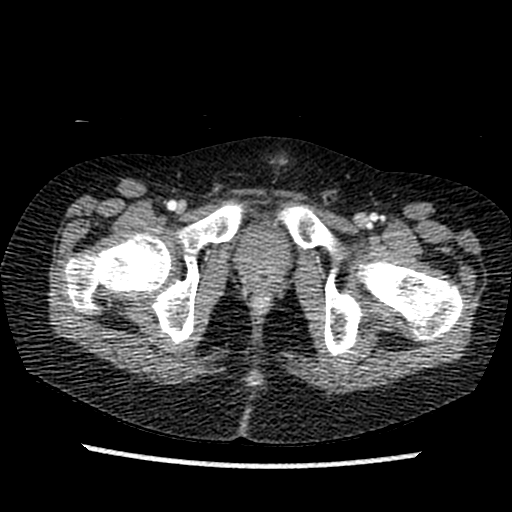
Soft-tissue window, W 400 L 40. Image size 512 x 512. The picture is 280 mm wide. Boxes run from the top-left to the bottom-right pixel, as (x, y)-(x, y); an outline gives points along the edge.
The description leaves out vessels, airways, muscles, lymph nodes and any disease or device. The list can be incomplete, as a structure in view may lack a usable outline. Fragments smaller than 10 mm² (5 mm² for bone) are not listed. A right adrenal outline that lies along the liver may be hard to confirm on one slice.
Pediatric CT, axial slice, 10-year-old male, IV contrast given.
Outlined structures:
- Upper right femur: outline (138, 236) (154, 238) (167, 250) (169, 267) (164, 280) (155, 287) (139, 290) (117, 290) (99, 283) (90, 296) (93, 308) (86, 312) (75, 307) (68, 293) (65, 276) (71, 258) (78, 253) (103, 252)
- Bladder: outline (258, 223) (267, 223) (277, 227) (286, 237) (291, 251) (291, 263) (287, 273) (280, 281) (268, 286) (255, 286) (248, 283) (239, 275) (233, 265) (233, 253) (240, 236) (247, 228)
- Rectum: (250, 291)-(270, 322)
- Upper left femur: outline (372, 264) (392, 264) (452, 284) (457, 289) (462, 304) (455, 323) (437, 337) (423, 340) (417, 338) (407, 319) (376, 296) (362, 279) (360, 269)
- Remaining bones: outline (228, 205) (239, 208) (236, 230) (228, 240) (208, 241) (194, 254) (199, 277) (194, 296) (193, 330) (186, 339) (176, 343) (160, 327) (160, 321) (152, 305) (158, 300) (157, 297) (161, 291) (165, 291) (176, 280) (182, 282) (187, 277) (188, 267) (184, 256) (188, 254) (179, 231) (191, 224) (197, 224); outline (293, 207) (303, 207) (308, 209) (323, 224) (333, 239) (333, 251) (327, 246) (321, 244) (304, 248) (295, 241) (286, 221) (281, 215) (283, 211); (324, 273)-(362, 355)
- Body surface (skin): outline (257, 136) (306, 140) (376, 168) (449, 179) (480, 192) (510, 218) (510, 299) (489, 359) (475, 386) (464, 398) (420, 419) (336, 443) (305, 447) (265, 447) (243, 441) (200, 443) (164, 437) (111, 419) (57, 392) (29, 370) (16, 344) (1, 298) (0, 262) (1, 253) (21, 215) (37, 192) (62, 171) (93, 158) (134, 153) (173, 155)